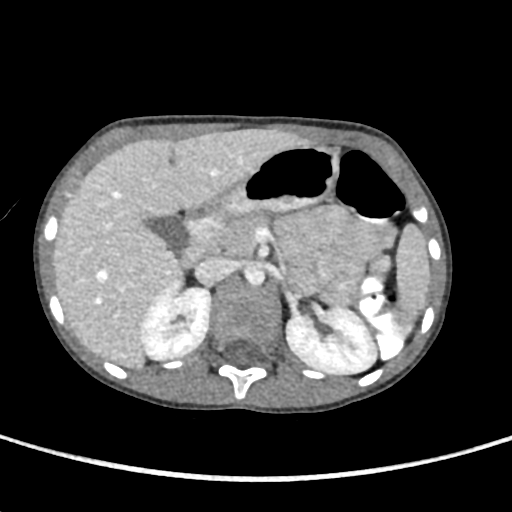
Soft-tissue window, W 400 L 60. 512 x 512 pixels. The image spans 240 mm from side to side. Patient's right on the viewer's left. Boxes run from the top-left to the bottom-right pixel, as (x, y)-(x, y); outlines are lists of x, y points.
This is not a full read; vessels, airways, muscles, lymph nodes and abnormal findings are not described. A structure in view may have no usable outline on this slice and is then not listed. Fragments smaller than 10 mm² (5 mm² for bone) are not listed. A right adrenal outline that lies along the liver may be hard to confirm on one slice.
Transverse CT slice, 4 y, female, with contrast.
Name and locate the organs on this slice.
| Structure | Location |
|---|---|
| Spinal canal | (231, 343)-(254, 364) |
| Liver | outline (250, 129) (292, 134) (309, 139) (311, 143) (274, 151) (237, 182) (191, 208) (146, 217) (144, 227) (173, 252) (183, 273) (156, 291) (142, 312) (138, 327) (138, 338) (145, 356) (142, 367) (123, 367) (92, 351) (70, 325) (55, 281) (55, 248) (62, 214) (85, 177) (103, 157) (136, 141) (186, 140) |
| Gallbladder | outline (162, 214) (171, 214) (176, 216) (186, 227) (189, 240) (184, 250) (178, 250) (167, 244) (150, 231) (146, 226) (145, 221) (148, 218) |
| Spleen | outline (410, 223) (419, 228) (425, 242) (429, 266) (429, 288) (425, 304) (419, 315) (411, 322) (403, 322) (398, 310) (396, 253) (403, 229) |
| Stomach | outline (316, 145) (331, 147) (336, 152) (333, 179) (327, 195) (320, 202) (283, 214) (255, 210) (229, 218) (221, 216) (213, 206) (215, 198) (240, 183) (276, 152) |
| Pancreas | outline (251, 213) (264, 213) (271, 216) (272, 218) (268, 225) (258, 227) (253, 231) (253, 237) (255, 241) (253, 253) (249, 257) (237, 257) (226, 253) (223, 249) (223, 241) (229, 223) (236, 218) |
| Duodenum | outline (205, 203) (208, 203) (225, 223) (220, 241) (220, 250) (217, 253) (205, 256) (198, 263) (187, 268) (182, 262) (182, 256) (190, 245) (191, 234) (183, 217) (188, 211) (198, 208); outline (293, 266) (306, 268) (317, 277) (319, 289) (314, 294) (309, 296) (303, 296) (291, 291) (288, 284) (288, 272) (290, 268) |
| Small intestine | outline (328, 205) (338, 206) (364, 222) (390, 222) (396, 228) (392, 247) (383, 252) (389, 255) (389, 270) (386, 273) (366, 273) (353, 304) (329, 305) (321, 300) (318, 275) (309, 267) (288, 265) (274, 234) (274, 217) |
| Large intestine | outline (348, 148) (358, 148) (370, 153) (404, 190) (408, 203) (401, 214) (385, 221) (372, 222) (358, 217) (337, 203) (333, 196) (337, 162) (340, 154); outline (368, 274) (384, 276) (384, 293) (392, 304) (399, 321) (406, 325) (413, 324) (413, 329) (405, 344) (386, 360) (382, 359) (378, 343) (358, 308) (360, 287) |
| Right kidney | outline (173, 280) (181, 281) (181, 292) (190, 287) (202, 287) (209, 292) (209, 326) (201, 343) (187, 354) (172, 359) (154, 360) (147, 355) (142, 345) (141, 322) (153, 298) |
| Left kidney | outline (332, 307) (351, 311) (365, 325) (376, 349) (375, 361) (368, 368) (347, 374) (325, 373) (305, 363) (290, 349) (286, 338) (288, 321) (291, 318) (307, 317) (322, 337) (328, 336) (334, 333) (326, 316) (328, 309) |
| Skeleton | (44, 217)-(57, 239); (50, 296)-(64, 323); (104, 362)-(126, 378); outline (223, 365) (230, 365) (239, 370) (246, 370) (252, 367) (258, 367) (262, 368) (266, 374) (263, 377) (254, 380) (248, 386) (242, 398) (237, 398) (235, 396) (234, 385) (231, 379) (219, 373) (219, 369); (303, 370)-(323, 378); (358, 370)-(382, 386); (413, 207)-(427, 221); (422, 308)-(433, 332); (428, 239)-(440, 259) |
| Outer skin contour | outline (165, 114) (296, 116) (350, 121) (384, 133) (401, 148) (435, 199) (451, 248) (451, 287) (443, 323) (427, 352) (406, 375) (371, 397) (327, 411) (285, 415) (235, 410) (192, 411) (155, 405) (122, 393) (93, 377) (71, 357) (50, 326) (36, 287) (33, 239) (40, 206) (61, 168) (95, 132) (125, 118) |